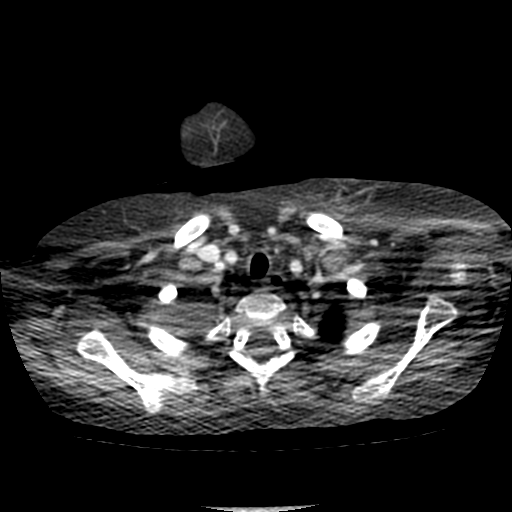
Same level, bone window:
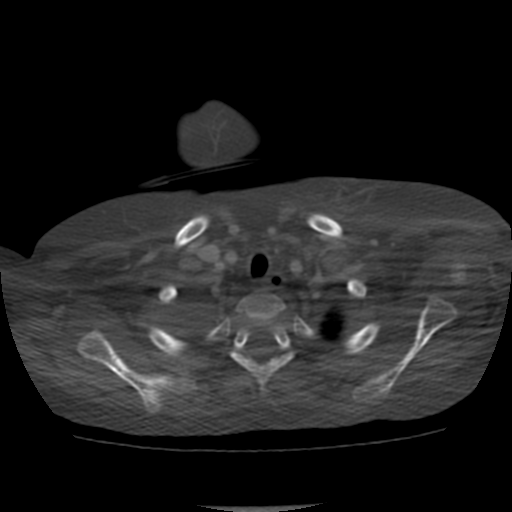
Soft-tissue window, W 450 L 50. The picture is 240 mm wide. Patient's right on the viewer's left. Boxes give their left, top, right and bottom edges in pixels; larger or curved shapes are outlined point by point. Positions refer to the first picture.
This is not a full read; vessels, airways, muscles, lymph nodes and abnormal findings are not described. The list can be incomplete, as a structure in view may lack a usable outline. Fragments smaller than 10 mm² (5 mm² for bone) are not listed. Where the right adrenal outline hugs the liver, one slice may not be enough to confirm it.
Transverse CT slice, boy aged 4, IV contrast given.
Anatomy:
Spinal canal at outline (256, 332) (266, 332) (273, 337) (275, 340) (275, 350) (272, 354) (265, 357) (257, 357) (252, 355) (248, 351) (248, 340). The esophagus is at left=261, top=270, right=285, bottom=289. The bones are at outline (93, 331) (102, 334) (131, 370) (142, 375) (159, 374) (172, 378) (183, 377) (188, 380) (189, 384) (194, 384) (196, 388) (178, 393) (164, 387) (159, 391) (161, 395) (160, 407) (156, 411) (150, 411) (144, 405) (138, 391) (132, 385) (118, 377) (104, 364) (87, 358) (79, 352) (78, 345) (84, 336); outline (152, 326) (162, 328) (182, 343) (178, 355) (166, 356) (154, 344) (149, 336); left=159, top=285, right=176, bottom=303; outline (196, 216) (204, 216) (208, 222) (207, 226) (197, 237) (185, 245) (176, 247) (176, 233) (184, 224); left=208, top=318, right=229, bottom=339; outline (241, 328) (244, 328) (249, 334) (243, 347) (239, 352) (245, 358) (255, 362) (258, 365) (263, 365) (273, 358) (279, 358) (290, 352) (293, 354) (292, 357) (286, 363) (276, 369) (268, 377) (263, 384) (263, 389) (261, 388) (257, 378) (230, 355) (230, 353) (235, 348) (234, 341) (238, 331); outline (262, 291) (276, 295) (284, 306) (269, 319) (269, 323) (263, 323) (252, 319) (247, 315) (244, 310) (240, 311) (238, 309) (238, 303) (242, 299) (249, 296) (253, 296); outline (296, 318) (301, 319) (307, 324) (312, 330) (312, 333) (310, 336) (307, 337) (300, 330) (294, 330) (290, 326) (286, 327) (283, 331) (289, 339) (289, 345) (283, 349) (280, 347) (280, 345) (274, 337) (273, 326) (279, 324) (289, 326) (294, 322); outline (313, 214) (323, 214) (336, 221) (341, 229) (339, 236) (328, 237) (322, 235) (311, 227) (308, 223) (308, 219); outline (370, 323) (375, 324) (378, 327) (375, 337) (371, 343) (366, 346) (361, 352) (350, 353) (346, 346) (348, 340) (355, 332) (361, 329) (366, 324); left=347, top=278, right=365, bottom=297; outline (434, 295) (450, 305) (457, 312) (457, 317) (449, 320) (430, 336) (427, 342) (396, 376) (395, 381) (387, 392) (371, 399) (357, 401) (352, 396) (352, 390) (395, 367) (409, 351) (415, 341) (421, 313) (426, 307) (428, 298). The skin surface is at outline (317, 177) (442, 186) (479, 200) (510, 223) (510, 299) (485, 367) (467, 394) (440, 411) (412, 419) (197, 436) (135, 435) (95, 427) (63, 416) (47, 402) (24, 363) (1, 300) (1, 249) (27, 252) (68, 218) (123, 196) (148, 192) (235, 190); outline (211, 104) (225, 106) (246, 120) (253, 129) (255, 142) (244, 156) (232, 163) (213, 168) (201, 168) (189, 163) (182, 155) (178, 144) (178, 130) (181, 122) (189, 114).